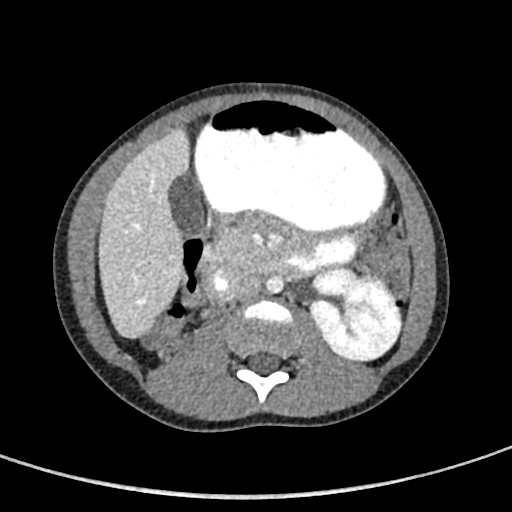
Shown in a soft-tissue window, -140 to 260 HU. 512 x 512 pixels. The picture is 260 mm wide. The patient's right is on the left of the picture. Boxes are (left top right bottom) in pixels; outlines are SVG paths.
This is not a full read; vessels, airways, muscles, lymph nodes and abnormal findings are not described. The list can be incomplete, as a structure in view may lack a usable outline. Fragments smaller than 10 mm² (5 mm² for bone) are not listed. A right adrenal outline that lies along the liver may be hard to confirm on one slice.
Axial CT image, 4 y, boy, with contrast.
Anatomy:
Liver: outline M179 127L188 137L189 166L177 173L165 189L169 221L180 240L179 277L170 301L154 314L151 325L137 335H122L111 321L100 277L99 244L104 207L113 185L128 164L153 141Z
Large intestine: outline M181 236L187 238L207 236L212 241L218 260L205 262L200 276V283L208 303L201 307L176 341L157 351H148L136 339L153 325L155 315L167 307L175 295L182 272Z; outline M388 196L397 204L401 212L411 261V289L403 318L400 308L381 279L370 274L362 275L352 268V262L361 249L356 229L380 211Z
Gallbladder: (166 170 208 236)
Stomach: outline M253 98H276L308 108L337 123L365 145L381 164L387 179V192L377 212L357 225L324 232L303 231L256 210L215 213L206 200L194 169L196 141L214 111Z
Duodenum: (202 262 242 302); (284 253 318 278)
Small intestine: outline M210 211L217 216L259 212L295 230L312 235L352 229L359 244V250L347 265L332 266L323 270L320 269L317 258L310 251H293L283 258L281 274L262 272V266L270 258L269 248L282 241L284 236L273 233L262 235L240 225L223 224L217 228L212 238L207 234Z
Pancreas: (214 226 268 269)
Left kidney: outline M332 268L372 276L391 295L400 314L401 326L394 342L381 355L367 360L348 359L337 354L322 335L311 312L314 300L326 301L341 312L344 310L340 295L321 294L314 284L319 274Z
Bones: outline M241 369L252 371L260 377H267L274 372L282 371L288 375V378L284 382L275 384L266 394L264 400L261 402L253 386L237 376V372Z; (245 301 291 321)
Skin surface: outline M234 82L305 86L325 92L359 111L390 139L407 160L439 219L449 269V300L441 335L427 359L404 385L375 407L350 419L317 427L259 426L222 432H194L165 425L129 405L95 375L73 346L60 318L54 291V238L64 204L79 178L112 141L150 112L190 92Z